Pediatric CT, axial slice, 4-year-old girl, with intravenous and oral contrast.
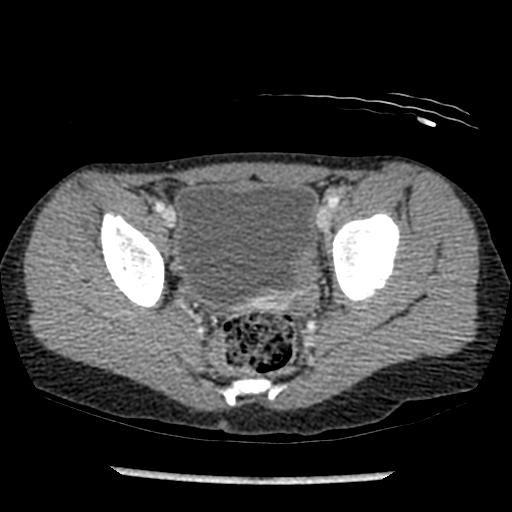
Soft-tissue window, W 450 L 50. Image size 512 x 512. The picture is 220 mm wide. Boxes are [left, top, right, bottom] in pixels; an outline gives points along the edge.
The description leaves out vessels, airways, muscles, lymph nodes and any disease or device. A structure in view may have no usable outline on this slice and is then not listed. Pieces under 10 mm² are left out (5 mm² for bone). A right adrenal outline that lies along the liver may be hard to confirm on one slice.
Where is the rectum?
Outline 254,307 285,308 293,314 301,337 299,361 293,369 281,374 241,377 223,374 214,367 210,356 211,324 216,318.
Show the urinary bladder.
Outline 245,183 292,184 309,190 315,200 309,246 297,275 286,288 245,303 211,305 190,289 176,258 178,192.
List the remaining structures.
- Skeleton: outline 108,213 114,217 120,216 147,238 162,259 163,286 158,299 151,306 141,306 133,302 115,284 106,266 101,234 104,216; outline 246,380 267,380 269,382 269,386 265,390 256,393 252,391 247,393 241,391 235,395 235,402 232,405 229,404 226,400 226,397 221,391 232,389 234,387 234,383 237,381; [268, 386, 284, 399]; outline 379,213 387,215 398,229 399,237 392,272 383,287 374,289 363,299 352,300 343,292 336,277 333,241 337,233 349,222 370,218
- Outer skin contour: outline 230,152 400,156 434,169 463,189 481,210 510,273 510,303 491,354 477,380 464,391 410,403 370,425 313,435 261,436 233,435 123,418 67,401 41,388 23,361 1,303 1,250 31,208 68,174 91,164 153,162